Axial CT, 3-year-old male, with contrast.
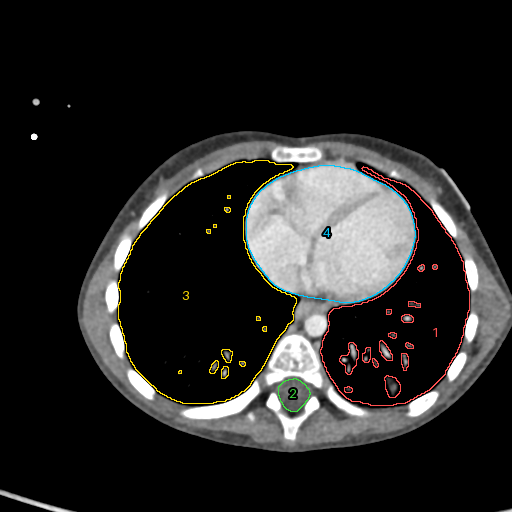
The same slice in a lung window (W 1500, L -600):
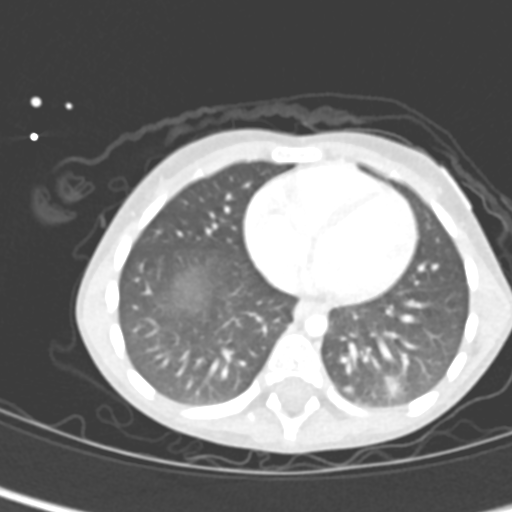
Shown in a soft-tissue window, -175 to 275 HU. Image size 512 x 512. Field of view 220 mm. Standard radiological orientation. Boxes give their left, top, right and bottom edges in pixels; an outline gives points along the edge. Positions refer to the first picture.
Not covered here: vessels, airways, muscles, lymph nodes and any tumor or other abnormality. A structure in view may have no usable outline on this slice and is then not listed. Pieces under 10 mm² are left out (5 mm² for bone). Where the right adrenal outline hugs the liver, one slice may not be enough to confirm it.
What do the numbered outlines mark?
1: left lung
2: vertebral canal
3: right lung
4: heart
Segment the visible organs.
- Right lung: outline (254, 160) (293, 166) (271, 178) (254, 193) (243, 217) (243, 239) (251, 261) (273, 287) (296, 298) (293, 320) (276, 340) (261, 370) (244, 391) (225, 401) (182, 403) (157, 391) (130, 361) (118, 319) (120, 273) (140, 233) (174, 195) (191, 182) (230, 164)
- Heart: outline (318, 165) (350, 168) (385, 184) (404, 200) (412, 215) (415, 237) (404, 267) (386, 287) (359, 301) (339, 302) (285, 291) (268, 279) (248, 248) (246, 217) (258, 192) (280, 176)
- Vertebral canal: left=278, top=378, right=310, bottom=411
- Esophagus: left=303, top=301, right=328, bottom=315
- Left lung: outline (363, 166) (384, 178) (405, 184) (432, 210) (457, 248) (469, 290) (469, 310) (463, 335) (445, 374) (424, 393) (393, 405) (370, 405) (346, 398) (330, 378) (320, 353) (328, 330) (329, 312) (333, 308) (366, 302) (386, 291) (406, 269) (418, 239) (416, 219) (406, 198) (385, 181) (362, 170) with a hole (381, 340) (390, 351) (391, 360) (381, 354) with a hole (350, 342) (356, 346) (358, 357) (348, 374) (339, 359) (348, 354) with a hole (387, 375) (394, 377) (400, 385) (394, 397) (390, 397) (385, 388) (384, 378)
- Bone: left=105, top=282, right=118, bottom=311; left=110, top=324, right=123, bottom=357; left=114, top=237, right=130, bottom=269; left=128, top=370, right=153, bottom=399; outline (164, 195) (165, 199) (161, 206) (147, 222) (140, 227) (139, 222) (144, 212) (152, 203); outline (255, 382) (257, 382) (259, 391) (238, 412) (217, 418) (191, 418) (183, 414) (184, 411) (189, 409) (205, 406) (214, 406) (229, 402) (246, 392); left=266, top=334, right=321, bottom=387; outline (272, 393) (276, 395) (280, 403) (278, 412) (289, 419) (295, 419) (302, 416) (305, 413) (305, 406) (307, 402) (312, 397) (314, 397) (318, 402) (318, 407) (313, 410) (297, 427) (294, 439) (288, 439) (284, 436) (284, 426) (278, 414) (267, 405) (268, 399); left=272, top=148, right=321, bottom=161; outline (330, 387) (341, 399) (350, 405) (362, 410) (364, 413) (362, 415) (356, 415) (349, 413) (339, 407) (330, 399) (328, 395) (328, 390); left=409, top=392, right=437, bottom=416; left=432, top=202, right=456, bottom=236; left=448, top=353, right=466, bottom=380; left=465, top=259, right=478, bottom=289; left=465, top=314, right=477, bottom=341
- Body surface (skin): outline (238, 131) (293, 136) (354, 133) (380, 138) (425, 156) (458, 187) (497, 264) (510, 281) (511, 329) (510, 337) (477, 379) (439, 414) (410, 431) (372, 443) (299, 452) (272, 451) (221, 443) (172, 427) (131, 402) (102, 372) (84, 340) (78, 319) (82, 283) (100, 243) (130, 196) (164, 161) (195, 142)